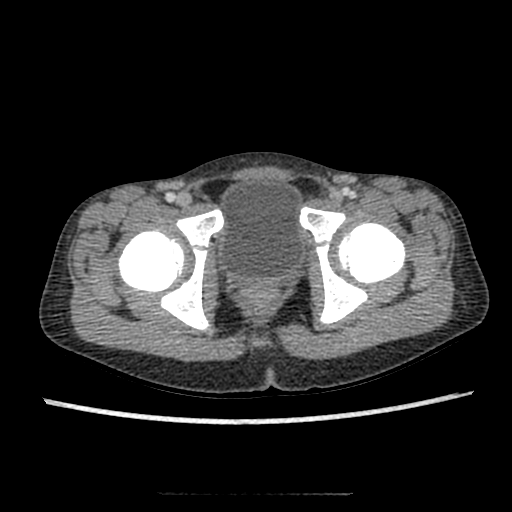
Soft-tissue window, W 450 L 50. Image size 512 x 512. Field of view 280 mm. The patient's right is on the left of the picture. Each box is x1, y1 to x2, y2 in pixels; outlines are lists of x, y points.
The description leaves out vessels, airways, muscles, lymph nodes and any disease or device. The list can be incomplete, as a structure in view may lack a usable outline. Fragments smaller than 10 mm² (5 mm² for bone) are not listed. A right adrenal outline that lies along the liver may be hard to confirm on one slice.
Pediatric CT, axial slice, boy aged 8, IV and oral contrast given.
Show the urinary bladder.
Outline [241, 182, 282, 183, 298, 192, 296, 216, 303, 250, 298, 264, 290, 271, 273, 277, 253, 277, 233, 273, 222, 265, 219, 244, 226, 229, 222, 198, 228, 188].
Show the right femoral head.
Outline [145, 232, 156, 232, 164, 235, 177, 244, 182, 253, 179, 273, 167, 287, 157, 291, 131, 285, 123, 279, 120, 273, 119, 261, 123, 250, 133, 238].
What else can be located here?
- Rectum: x1=242 y1=283 x2=275 y2=317
- Left femoral head: outline [365, 223, 376, 223, 385, 227, 401, 242, 404, 248, 404, 259, 401, 266, 391, 275, 372, 282, 356, 279, 343, 266, 339, 258, 340, 244, 354, 228]
- Other bones: outline [194, 248, 207, 251, 203, 268, 204, 272, 201, 290, 203, 314, 208, 323, 205, 329, 198, 329, 184, 323, 161, 306, 161, 298, 163, 296, 177, 289, 191, 277, 195, 266]; x1=176 y1=209 x2=223 y2=246; x1=299 y1=207 x2=345 y2=242; outline [326, 244, 329, 246, 327, 258, 332, 271, 347, 283, 363, 290, 367, 295, 366, 300, 356, 308, 341, 319, 331, 323, 324, 323, 320, 319, 324, 307, 324, 288, 316, 248]
- Outer skin contour: outline [246, 152, 276, 152, 340, 170, 405, 176, 422, 180, 443, 191, 463, 218, 486, 283, 488, 303, 482, 320, 469, 331, 408, 363, 350, 385, 306, 391, 222, 394, 174, 389, 132, 377, 70, 352, 46, 335, 40, 322, 42, 293, 60, 233, 82, 202, 107, 188, 170, 177, 223, 156]